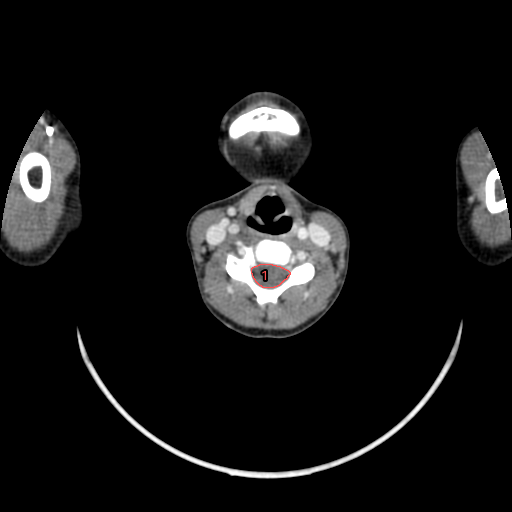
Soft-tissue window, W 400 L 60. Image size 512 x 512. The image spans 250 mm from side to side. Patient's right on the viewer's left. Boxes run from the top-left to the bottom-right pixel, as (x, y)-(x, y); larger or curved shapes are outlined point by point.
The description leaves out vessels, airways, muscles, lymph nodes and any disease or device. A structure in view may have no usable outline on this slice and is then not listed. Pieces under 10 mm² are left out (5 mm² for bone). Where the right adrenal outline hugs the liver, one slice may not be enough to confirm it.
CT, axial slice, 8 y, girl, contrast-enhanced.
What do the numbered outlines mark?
1: spinal canal
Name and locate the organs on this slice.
Spinal canal: outline (259, 264) (272, 264) (280, 266) (288, 270) (290, 274) (277, 286) (262, 287) (255, 281) (251, 273) (251, 268). Bones: outline (30, 153) (38, 153) (42, 155) (48, 161) (50, 166) (50, 188) (46, 197) (41, 201) (35, 201) (28, 197) (19, 181) (20, 164) (22, 160); outline (242, 248) (252, 249) (254, 265) (250, 268) (250, 277) (255, 284) (264, 289) (274, 289) (280, 286) (290, 278) (290, 272) (294, 268) (308, 261) (314, 268) (313, 276) (303, 284) (293, 285) (285, 289) (277, 297) (275, 302) (269, 301) (260, 304) (256, 300) (257, 297) (251, 288) (245, 282) (233, 279) (225, 268) (227, 257) (230, 254) (238, 259) (242, 259) (244, 257) (244, 255) (240, 252); outline (263, 106) (271, 107) (274, 109) (282, 109) (287, 112) (296, 121) (298, 127) (297, 131) (294, 134) (288, 134) (277, 130) (251, 130) (235, 138) (231, 135) (230, 127) (238, 117) (253, 109); outline (265, 239) (283, 242) (288, 246) (290, 252) (286, 263) (282, 265) (269, 263) (262, 261) (258, 258) (256, 254) (257, 246) (262, 240); outline (494, 169) (496, 170) (496, 174) (498, 176) (503, 191) (505, 209) (493, 213) (488, 209) (485, 202) (485, 182) (488, 174). The skin surface is at outline (47, 117) (57, 119) (66, 128) (77, 148) (82, 218) (75, 232) (48, 259) (36, 265) (23, 265) (1, 254) (1, 208) (28, 139) (38, 123); outline (260, 92) (286, 98) (304, 116) (311, 134) (311, 150) (299, 175) (298, 186) (306, 197) (340, 219) (349, 243) (345, 278) (334, 302) (312, 325) (286, 337) (244, 335) (218, 320) (200, 294) (187, 240) (193, 216) (204, 206) (231, 193) (237, 185) (236, 176) (218, 146) (220, 124) (234, 104); outline (469, 136) (478, 137) (487, 148) (510, 207) (511, 254) (510, 260) (506, 262) (487, 264) (479, 261) (465, 248) (458, 234) (456, 158) (460, 145).